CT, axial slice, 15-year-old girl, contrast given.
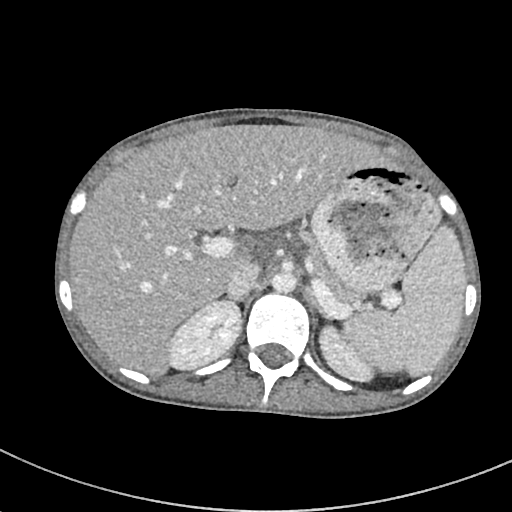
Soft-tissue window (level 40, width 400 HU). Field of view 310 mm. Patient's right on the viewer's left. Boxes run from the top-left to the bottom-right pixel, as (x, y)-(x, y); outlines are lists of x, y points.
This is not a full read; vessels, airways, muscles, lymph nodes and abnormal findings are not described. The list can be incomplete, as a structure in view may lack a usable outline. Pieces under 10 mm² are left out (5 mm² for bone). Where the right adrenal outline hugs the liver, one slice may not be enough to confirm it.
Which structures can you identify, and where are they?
| Organ or tissue | Where |
|---|---|
| Spinal canal | (263, 350)-(281, 367) |
| Liver | outline (246, 125) (296, 127) (348, 136) (372, 146) (399, 164) (367, 164) (351, 169) (339, 176) (310, 208) (295, 219) (264, 231) (249, 231) (257, 243) (256, 249) (227, 281) (220, 296) (198, 307) (172, 330) (165, 347) (166, 368) (162, 375) (149, 376) (114, 361) (98, 348) (80, 322) (70, 284) (70, 241) (90, 196) (118, 166) (159, 140) (208, 128) |
| Spleen | outline (441, 226) (448, 226) (453, 231) (464, 266) (463, 308) (455, 338) (444, 357) (423, 375) (382, 373) (347, 341) (343, 324) (361, 312) (378, 309) (392, 312) (400, 308) (404, 303) (404, 278) (434, 231) |
| Stomach | outline (376, 165) (392, 167) (419, 179) (436, 199) (442, 215) (404, 273) (384, 289) (367, 293) (349, 286) (331, 270) (312, 232) (311, 218) (319, 200) (339, 178) (355, 169) |
| Pancreas | outline (302, 230) (308, 232) (314, 238) (321, 251) (323, 259) (331, 273) (345, 285) (361, 292) (363, 294) (362, 296) (348, 303) (343, 303) (336, 298) (323, 278) (315, 272) (310, 248) (298, 234) |
| Right adrenal gland | (228, 293)-(250, 300) |
| Left adrenal gland | outline (305, 285) (308, 286) (313, 298) (319, 307) (324, 313) (330, 316) (333, 319) (332, 320) (324, 317) (314, 307) (314, 322) (312, 322) (312, 314) (310, 310) (311, 301) (304, 288) |
| Right kidney | outline (218, 300) (230, 300) (239, 308) (241, 329) (232, 346) (219, 358) (195, 369) (179, 370) (172, 367) (167, 361) (167, 346) (174, 331) (206, 304) |
| Left kidney | outline (329, 325) (333, 327) (372, 368) (373, 376) (371, 379) (366, 381) (350, 379) (334, 370) (327, 363) (320, 344) (320, 333) (325, 326) |
| Skeleton | (59, 281)-(71, 309); (71, 194)-(85, 213); (120, 368)-(148, 383); (196, 359)-(229, 374); outline (274, 294) (292, 298) (303, 307) (307, 315) (308, 336) (297, 358) (298, 364) (293, 373) (290, 376) (278, 377) (264, 402) (263, 377) (250, 368) (249, 354) (251, 352) (255, 354) (270, 369) (278, 369) (295, 358) (293, 353) (280, 343) (268, 342) (252, 347) (248, 341) (247, 326) (254, 304) (262, 297); outline (306, 354) (309, 355) (312, 361) (322, 371) (346, 383) (351, 387) (351, 389) (340, 390) (327, 382) (317, 371) (306, 362) (304, 358); (404, 376)-(430, 394); (440, 196)-(455, 213); (465, 285)-(476, 314) |
| Outer skin contour | outline (229, 108) (305, 110) (375, 126) (406, 142) (453, 193) (473, 239) (481, 300) (477, 321) (463, 354) (449, 375) (427, 396) (395, 411) (336, 419) (187, 407) (144, 399) (120, 389) (102, 376) (78, 349) (62, 319) (54, 290) (58, 232) (64, 209) (75, 187) (102, 154) (128, 136) (184, 116) |